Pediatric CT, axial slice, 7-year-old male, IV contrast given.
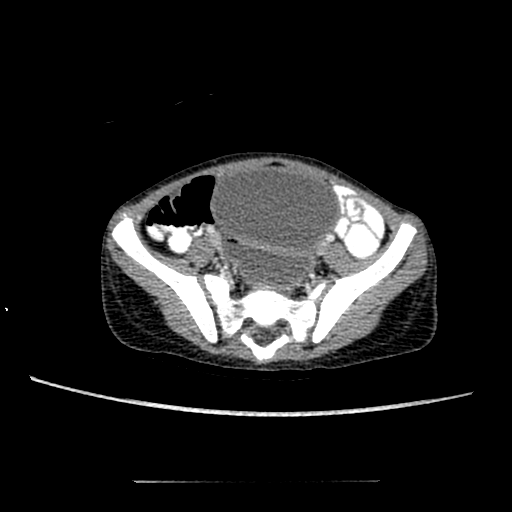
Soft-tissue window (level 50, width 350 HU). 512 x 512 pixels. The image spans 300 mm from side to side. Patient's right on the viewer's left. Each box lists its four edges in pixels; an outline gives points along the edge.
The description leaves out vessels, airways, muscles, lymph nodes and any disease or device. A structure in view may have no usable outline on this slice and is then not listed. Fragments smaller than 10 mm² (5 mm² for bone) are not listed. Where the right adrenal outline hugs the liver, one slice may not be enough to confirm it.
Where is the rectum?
Outline (225, 236) (265, 248) (310, 253) (312, 255) (311, 260) (302, 280) (293, 288) (278, 289) (251, 285) (240, 277) (229, 262) (223, 247).
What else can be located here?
- Small bowel: outline (334, 184) (348, 187) (362, 195) (383, 218) (384, 233) (381, 241) (375, 251) (365, 258) (358, 259) (352, 256) (342, 240) (333, 231) (341, 212) (340, 202) (333, 187)
- Large bowel: outline (201, 173) (212, 173) (216, 176) (210, 203) (215, 223) (205, 225) (203, 234) (191, 240) (190, 248) (186, 253) (178, 253) (163, 242) (153, 241) (146, 234) (143, 228) (143, 217) (158, 199)
- Bladder: outline (262, 167) (299, 170) (332, 187) (338, 207) (337, 218) (314, 248) (298, 251) (261, 245) (231, 235) (216, 220) (213, 199) (218, 182) (229, 174)
- Bone: outline (125, 217) (131, 219) (138, 239) (152, 257) (178, 273) (195, 276) (212, 312) (216, 330) (215, 341) (206, 338) (175, 291) (152, 271) (130, 256) (115, 240) (112, 232); outline (206, 275) (218, 277) (223, 275) (229, 288) (228, 297) (235, 302) (259, 290) (274, 292) (294, 302) (302, 302) (309, 299) (310, 294) (317, 286) (322, 283) (325, 285) (313, 300) (316, 311) (313, 324) (306, 328) (304, 338) (299, 341) (293, 336) (289, 321) (282, 317) (269, 324) (261, 324) (247, 316) (233, 333) (225, 331) (218, 313) (218, 306) (206, 287) (204, 279); outline (243, 334) (250, 338) (258, 346) (264, 348) (283, 335) (287, 336) (289, 340) (278, 347) (271, 357) (259, 359) (253, 353) (251, 348) (242, 341) (241, 336); outline (403, 223) (409, 224) (416, 231) (401, 259) (391, 271) (363, 291) (348, 306) (324, 337) (317, 342) (313, 341) (312, 336) (319, 319) (321, 303) (336, 283) (336, 280) (356, 274) (379, 259) (389, 247)
- Body surface (skin): outline (240, 152) (283, 152) (314, 158) (341, 170) (418, 217) (431, 240) (437, 268) (437, 323) (432, 338) (425, 346) (404, 355) (338, 369) (253, 372) (212, 367) (169, 355) (139, 351) (123, 344) (114, 335) (104, 315) (100, 288) (102, 239) (112, 215) (126, 201) (173, 174) (219, 156)